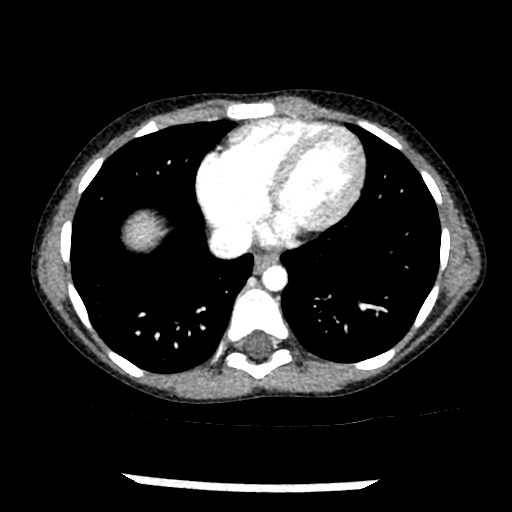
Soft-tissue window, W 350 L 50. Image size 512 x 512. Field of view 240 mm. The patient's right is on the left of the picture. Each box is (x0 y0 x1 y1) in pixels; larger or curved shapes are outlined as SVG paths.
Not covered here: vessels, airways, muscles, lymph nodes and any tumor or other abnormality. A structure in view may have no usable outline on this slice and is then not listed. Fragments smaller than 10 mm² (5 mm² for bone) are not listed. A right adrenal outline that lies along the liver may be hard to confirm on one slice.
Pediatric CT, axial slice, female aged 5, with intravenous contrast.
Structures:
The right lung is at outline M220 120H227L233 125L199 161L193 178V194L202 220L207 251L219 260H235L248 254L252 258L251 272L235 295L227 324L207 358L180 371L145 369L115 351L100 336L74 284L71 252L76 211L82 195L103 164L129 142L173 126Z with a hole M145 201L166 204L177 211L180 214L176 218L179 227L155 256L130 257L119 248L115 229L131 207Z. Liver at outline M141 210H150L158 214L163 219L166 227V234L151 250L146 252L136 251L129 248L122 237V230L128 218Z. Heart: outline M270 118L340 125L357 137L365 160L361 190L342 217L296 245L275 249L234 242L217 235L208 225L196 194L198 170L208 152L235 129Z. Spinal canal: outline M253 332H262L267 335L271 341L270 351L266 355L259 358H255L249 355L246 352L244 346L245 339Z. Esophagus: (254 254 273 274). The left lung is at outline M351 126L362 128L398 150L418 172L437 210L439 263L433 284L404 335L381 353L359 361L340 362L308 350L288 323L282 311V293L288 283V271L280 258L283 253L307 244L338 223L360 198L366 180L367 160L364 146Z with a hole M359 302L380 305L386 310L377 313L370 309L362 311L357 305Z. Skeleton at (60 222 71 261); (68 285 89 327); (78 158 102 192); (109 352 142 376); (136 121 157 136); outline M281 349L287 350L291 359L288 362L283 363L274 368L261 378H256L245 370L228 365L227 357L233 353L242 354L249 364L260 365L269 362L272 359L273 354Z; outline M258 103L271 104L274 108L273 112L270 115L255 118L252 117L239 119L228 115V108L230 106L237 104Z; outline M254 288L265 292L276 303L281 320L287 331L285 337L279 338L258 328L253 329L236 340H232L228 336L233 312L238 299L247 291Z; (356 350 394 369); outline M360 122H366L385 132L396 140L401 147L398 148L388 143L363 127L360 124Z; (415 287 438 326); (422 171 441 203); (440 229 450 268). Outer skin contour at outline M288 89L326 90L370 100L399 115L425 138L459 183L481 233L486 265L475 296L452 326L427 349L381 381L344 395L179 403L148 394L111 375L84 356L62 334L43 306L32 280L31 260L36 230L62 177L81 150L102 129L149 102L190 94Z.